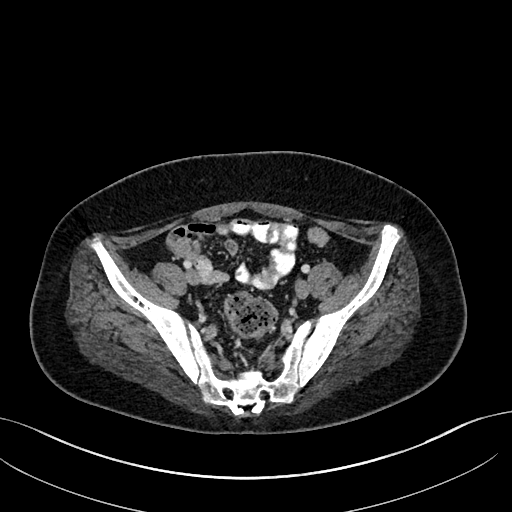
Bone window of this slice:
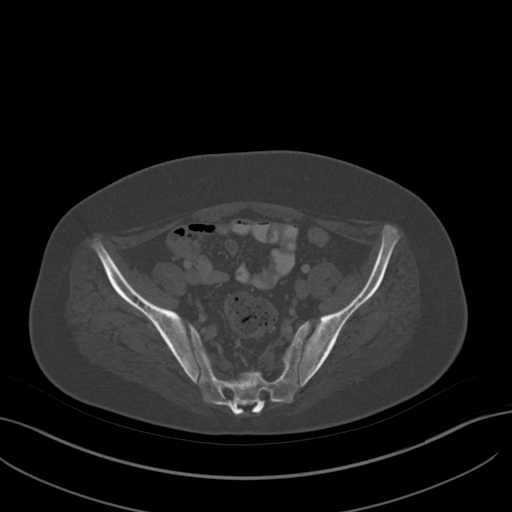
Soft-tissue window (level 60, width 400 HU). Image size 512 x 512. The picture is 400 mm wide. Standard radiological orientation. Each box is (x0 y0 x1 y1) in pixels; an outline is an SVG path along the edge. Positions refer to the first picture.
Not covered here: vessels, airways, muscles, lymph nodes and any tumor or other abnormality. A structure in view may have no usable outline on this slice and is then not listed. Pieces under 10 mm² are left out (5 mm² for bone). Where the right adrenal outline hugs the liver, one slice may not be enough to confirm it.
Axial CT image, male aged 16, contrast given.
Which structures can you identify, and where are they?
- Small intestine: outline M235 218L293 222L297 225L295 263L290 272L282 276L273 288L259 289L251 284L241 283L235 279L234 274L242 262L251 274L259 273L268 265L269 252L278 248L277 244L262 242L251 234L241 236L232 232L230 237L238 245L233 257L224 246V235H204L201 253L208 258L215 270L224 271L229 276L225 282L209 285L200 283L190 261L174 254L166 246L167 234L176 226L190 222L224 224Z
- Large intestine: (224 290 278 338); (306 227 330 247)
- Bones: outline M387 225L393 227L399 237L378 288L345 321L323 363L297 389L291 400L272 401L270 393L261 389L258 397L264 405L258 413L252 411L255 402L239 403L237 406L243 412L235 414L227 405L204 399L205 393L200 384L184 371L151 321L112 287L93 247L97 242L102 245L126 281L142 297L180 317L193 354L195 348L189 324L196 330L211 370L219 380L237 381L246 372H259L265 381L273 382L283 371V358L298 328L305 322L310 323L301 345V357L319 319L342 309L361 291L371 273L382 242V231Z with a hole M223 387L234 391L232 400L224 397Z
- Skin surface: outline M269 150L306 152L358 166L408 190L431 210L441 223L455 254L467 311L461 346L447 369L422 391L376 413L324 429L275 435H210L157 425L91 405L57 387L36 360L30 340V306L46 247L62 218L99 190L157 164L205 154Z